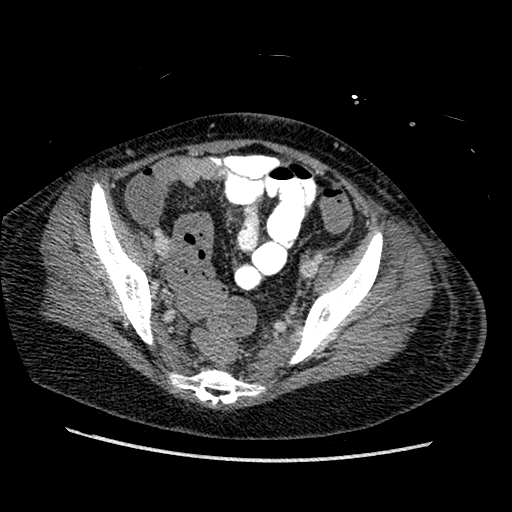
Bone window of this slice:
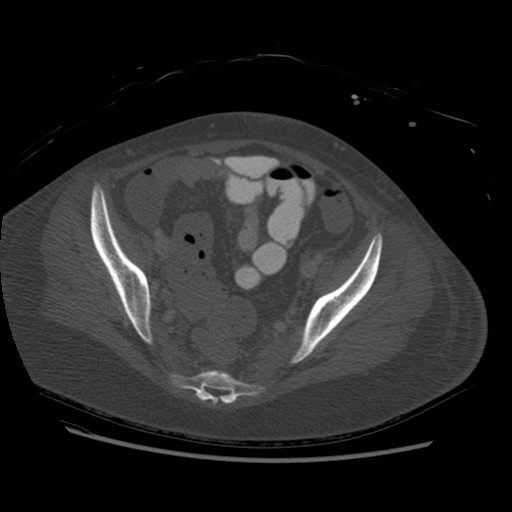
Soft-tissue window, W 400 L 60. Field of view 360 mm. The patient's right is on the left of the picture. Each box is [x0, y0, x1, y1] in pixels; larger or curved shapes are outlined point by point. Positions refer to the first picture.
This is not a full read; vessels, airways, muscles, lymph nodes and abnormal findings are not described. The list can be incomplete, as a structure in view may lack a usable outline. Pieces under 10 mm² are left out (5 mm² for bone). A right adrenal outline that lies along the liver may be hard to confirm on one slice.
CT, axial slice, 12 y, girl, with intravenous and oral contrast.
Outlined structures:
- Small intestine: outline 214,153 290,160 308,168 315,178 313,200 298,239 287,249 285,264 253,290 241,288 233,277 233,268 242,252 239,245 241,224 238,212 230,202 224,178 211,160
- Large intestine: outline 174,155 204,158 215,167 218,177 214,181 200,180 193,188 175,185 158,223 152,227 141,226 132,219 128,212 125,200 126,185 141,169; outline 201,212 209,213 213,222 210,263 216,277 228,292 247,299 255,310 255,326 248,335 235,338 221,335 206,325 207,317 188,321 174,299 163,259 167,244 180,217; [315, 184, 352, 234]
- Rectum: [190, 327, 238, 367]
- Bones: outline 96,184 104,193 112,227 121,248 140,267 148,280 151,296 149,316 151,343 146,342 139,335 123,309 120,309 119,306 122,303 106,268 97,257 90,232 90,203 92,190; outline 208,370 225,372 237,381 254,385 257,388 261,386 263,389 255,395 239,395 231,403 224,403 218,399 214,404 210,399 201,400 195,394 193,389 179,387 172,382 172,374 189,379 203,371 with a hole 207,386 224,388 228,393 225,396 210,396 205,392 205,388; outline 378,232 382,238 380,260 375,279 368,292 329,334 332,338 324,338 322,340 324,343 320,343 309,355 296,363 291,363 301,343 300,332 303,330 314,302 321,295 335,289 347,278 360,262 371,239
- Skin surface: outline 228,112 272,114 315,126 363,155 407,197 469,273 485,308 487,329 483,350 473,369 457,386 400,417 362,431 328,439 225,444 146,429 103,415 44,389 32,378 16,344 1,294 2,219 65,172 103,150 186,120